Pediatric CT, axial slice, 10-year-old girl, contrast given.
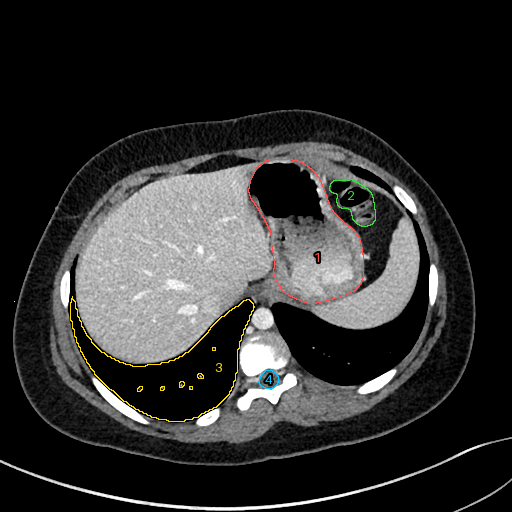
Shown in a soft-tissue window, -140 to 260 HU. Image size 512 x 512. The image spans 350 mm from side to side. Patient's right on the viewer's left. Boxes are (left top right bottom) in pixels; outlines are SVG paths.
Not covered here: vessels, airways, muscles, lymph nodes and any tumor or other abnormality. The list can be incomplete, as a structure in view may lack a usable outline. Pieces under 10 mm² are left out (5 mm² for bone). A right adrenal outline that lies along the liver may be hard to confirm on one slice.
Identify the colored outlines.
1: stomach
2: large bowel
3: right lung
4: vertebral canal
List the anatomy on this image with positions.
| Structure | Location |
|---|---|
| Vertebral canal | (258 370 278 388) |
| Right lung | outline M72 296L81 325L91 341L108 356L133 366L159 364L181 356L221 316L249 299L254 307L239 342L237 372L229 394L216 407L184 421L158 419L135 409L109 389L86 362L70 320Z |
| Left lung | outline M420 239L429 263L427 306L423 324L411 348L392 367L360 383H333L310 372L294 356L280 332L273 306L286 304L344 330H373L389 324L406 309L416 291L422 259Z; (353 168 381 184) |
| Esophagus | (253 280 276 299) |
| Liver | outline M250 163L254 166L247 179L246 195L268 243L271 261L267 273L249 279L239 296L191 344L175 355L134 362L103 349L84 325L76 297L78 261L98 227L130 196L155 181Z |
| Spleen | outline M405 217L411 223L418 248L416 280L405 306L388 321L364 328L339 325L316 314L313 311L315 306L357 294L382 275L388 262L392 236L399 221Z |
| Stomach | outline M269 159L297 160L311 168L319 177L333 211L359 237L363 277L355 290L316 303L301 301L281 290L273 274L270 231L248 192L256 167Z |
| Large bowel | (329 179 375 226) |
| Bone | (60 272 69 305); outline M94 379H96L102 384L119 400L139 414L146 421V423H142L132 419L115 408L97 389L94 384Z; outline M216 409L219 413L217 418L213 422L207 425H199L197 423L198 419L203 415Z; outline M287 374L294 375L296 378V383L290 388L284 390L279 395L275 403H272L265 397H256L251 401L247 409H240L238 406V400L249 389H272L281 384Z; outline M255 337H258L251 342L253 344L257 343L263 344L265 346H270L274 350V358L276 360L278 358H282L285 360V364L277 369L268 367L255 375H247L242 369L240 362V354L242 348L252 338Z; outline M391 370L395 371L394 374L380 388L367 393H361L359 391V389L366 383Z; outline M396 187L402 189L411 198L415 205V212L411 211L403 204L395 192L394 189Z; (429 265 437 303) |
| Body surface (skin) | outline M276 110L322 112L369 130L392 147L424 179L445 207L463 243L475 295L471 351L454 388L426 414L379 437L236 467H200L134 455L74 439L52 427L37 413L24 393L16 369L12 336L18 298L30 261L72 178L101 150L136 132L189 122L229 120Z |